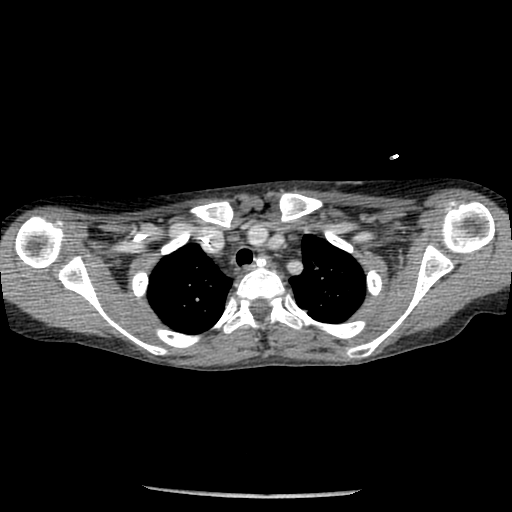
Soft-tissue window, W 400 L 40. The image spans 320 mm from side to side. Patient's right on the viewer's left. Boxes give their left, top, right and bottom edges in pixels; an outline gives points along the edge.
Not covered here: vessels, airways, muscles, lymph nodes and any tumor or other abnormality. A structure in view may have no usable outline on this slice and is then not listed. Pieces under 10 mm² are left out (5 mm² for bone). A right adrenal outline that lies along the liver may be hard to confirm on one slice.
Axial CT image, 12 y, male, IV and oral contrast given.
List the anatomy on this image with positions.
[{"structure": "spinal canal", "location": ["outline (257, 299) (265, 300) (270, 307) (270, 311) (264, 319) (259, 319) (255, 317) (251, 311) (251, 306)"]},
{"structure": "right lung", "location": ["outline (188, 244) (198, 245) (231, 281) (219, 318) (199, 333) (185, 333) (172, 328) (161, 319) (148, 300) (148, 286) (154, 268) (165, 256)"]},
{"structure": "left lung", "location": ["outline (308, 234) (346, 252) (363, 273) (363, 299) (342, 321) (319, 321) (296, 301) (290, 279) (299, 276) (304, 270) (302, 239)"]},
{"structure": "esophagus", "location": ["left=253, top=253, right=270, bottom=267"]},
{"structure": "bones", "location": ["outline (33, 217) (39, 217) (46, 222) (49, 222) (55, 228) (61, 230) (62, 233) (57, 256) (51, 263) (41, 268) (27, 264) (18, 255) (15, 248) (16, 237) (20, 228)", "outline (78, 256) (84, 265) (97, 300) (104, 313) (130, 335) (145, 344) (165, 350) (164, 353) (153, 353) (130, 339) (111, 325) (82, 295) (68, 289) (62, 283) (58, 275) (60, 271)", "outline (141, 272) (145, 273) (147, 276) (147, 283) (143, 293) (140, 296) (137, 296) (132, 288) (132, 280) (135, 275)", "outline (159, 330) (168, 330) (185, 336) (196, 337) (197, 340) (186, 347) (176, 347) (170, 345) (161, 339) (158, 335)", "outline (182, 232) (187, 232) (189, 234) (188, 239) (183, 244) (168, 253) (162, 253) (162, 248) (175, 239)", "outline (215, 202) (227, 202) (231, 208) (233, 214) (229, 223) (229, 227) (225, 227) (212, 222) (207, 222) (192, 211) (192, 209) (195, 207)", "outline (258, 268) (263, 268) (273, 272) (279, 278) (283, 291) (271, 298) (257, 296) (248, 300) (249, 304) (247, 307) (252, 315) (255, 326) (243, 324) (230, 332) (224, 331) (223, 324) (219, 327) (215, 327) (232, 299) (235, 302) (235, 310) (233, 312) (235, 314) (239, 311) (241, 300) (246, 300) (248, 298) (242, 297) (237, 293) (238, 287) (247, 274)", "outline (288, 295) (298, 308) (312, 320) (321, 324) (339, 325) (361, 321) (364, 323) (364, 325) (355, 335) (349, 338) (342, 338) (329, 333) (319, 325) (312, 323) (306, 324) (303, 320) (300, 321) (301, 325) (298, 328) (292, 327) (277, 319) (272, 321) (270, 316) (273, 308) (271, 301) (275, 298) (281, 298) (281, 306) (288, 312) (289, 310) (286, 306) (286, 297)", "outline (284, 194) (299, 194) (309, 198) (313, 198) (318, 200) (321, 203) (321, 205) (309, 213) (298, 218) (283, 221) (282, 211) (280, 209) (280, 200)", "outline (327, 231) (332, 232) (337, 237) (348, 243) (352, 247) (352, 251) (347, 251) (330, 242) (325, 236) (325, 233)", "outline (430, 245) (451, 262) (452, 267) (450, 270) (440, 276) (429, 287) (400, 324) (369, 354) (364, 357) (359, 355) (351, 356) (348, 353) (350, 349) (373, 341) (386, 332) (405, 313) (414, 295) (422, 258) (426, 248)", "outline (370, 271) (374, 271) (380, 277) (381, 280) (381, 288) (376, 295) (374, 295) (368, 288) (367, 275)", "outline (473, 202) (483, 205) (490, 213) (494, 223) (493, 236) (487, 243) (470, 252) (455, 251) (451, 249) (444, 240) (443, 229) (445, 217) (450, 210) (456, 210) (462, 204) (466, 205)"]},
{"structure": "skin surface", "location": ["outline (416, 178) (455, 178) (474, 182) (495, 192) (510, 214) (511, 281) (507, 303) (498, 312) (478, 315) (457, 334) (440, 343) (353, 365) (269, 365) (202, 371) (150, 363) (86, 345) (26, 337) (13, 328) (1, 298) (1, 222) (18, 208) (36, 200) (73, 194) (147, 196) (280, 180)"]}]